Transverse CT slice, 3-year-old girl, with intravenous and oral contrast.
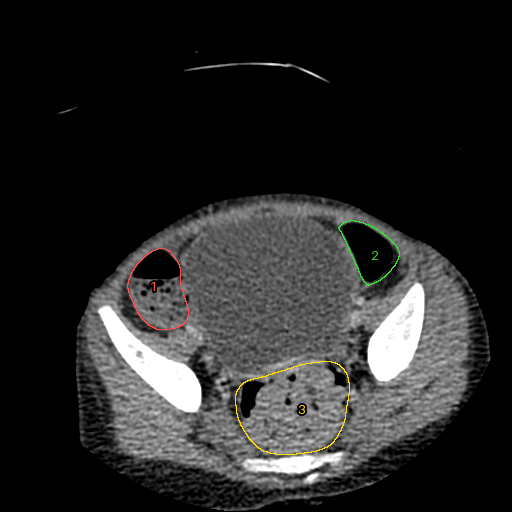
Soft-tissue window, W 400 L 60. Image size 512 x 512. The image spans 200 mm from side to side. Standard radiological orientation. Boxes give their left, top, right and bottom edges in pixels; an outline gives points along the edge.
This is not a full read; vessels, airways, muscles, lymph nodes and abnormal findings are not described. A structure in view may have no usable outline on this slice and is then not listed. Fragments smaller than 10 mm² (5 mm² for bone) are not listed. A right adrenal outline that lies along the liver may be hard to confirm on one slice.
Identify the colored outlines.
1: large bowel
2: small bowel
3: rectum
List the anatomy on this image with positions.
Large bowel: outline (157, 248) (167, 249) (177, 260) (180, 267) (180, 284) (188, 308) (185, 322) (170, 329) (156, 329) (148, 325) (138, 314) (127, 288) (128, 279) (136, 264) (146, 254)
Bladder: outline (269, 211) (313, 217) (336, 235) (353, 265) (355, 298) (345, 328) (332, 344) (285, 367) (237, 377) (212, 359) (200, 339) (184, 290) (182, 254) (195, 236) (215, 224)
Rectum: outline (319, 361) (339, 364) (348, 377) (345, 419) (337, 437) (327, 447) (304, 453) (275, 454) (258, 448) (248, 438) (237, 417) (235, 394) (239, 386) (253, 378)
Small bowel: outline (349, 220) (363, 222) (376, 228) (386, 235) (399, 251) (398, 259) (391, 270) (380, 280) (369, 285) (360, 276) (338, 228) (343, 222)
Bone: outline (103, 306) (109, 306) (125, 327) (144, 345) (169, 360) (184, 364) (192, 371) (200, 386) (200, 403) (195, 411) (185, 411) (176, 407) (131, 367) (112, 341) (98, 311); outline (337, 453) (340, 453) (341, 455) (338, 457) (339, 458) (336, 461) (324, 461) (316, 467) (311, 467) (307, 470) (300, 472) (286, 472) (274, 470) (251, 471) (245, 468) (243, 465) (243, 462) (247, 459) (253, 460) (260, 458) (263, 460) (278, 460) (281, 458) (290, 458) (304, 455) (319, 458) (326, 455); left=303, top=473, right=319, bottom=483; outline (416, 283) (421, 286) (424, 294) (423, 319) (417, 346) (407, 367) (387, 381) (381, 381) (376, 378) (368, 363) (370, 338)
Body surface (skin): outline (270, 192) (299, 192) (338, 200) (440, 252) (463, 275) (477, 297) (487, 326) (489, 351) (475, 386) (453, 418) (418, 453) (376, 481) (323, 501) (310, 510) (303, 510) (303, 507) (281, 510) (277, 506) (261, 511) (232, 511) (204, 506) (204, 510) (200, 510) (191, 503) (121, 473) (85, 443) (78, 425) (76, 403) (76, 332) (86, 303) (96, 287) (165, 226) (211, 202)